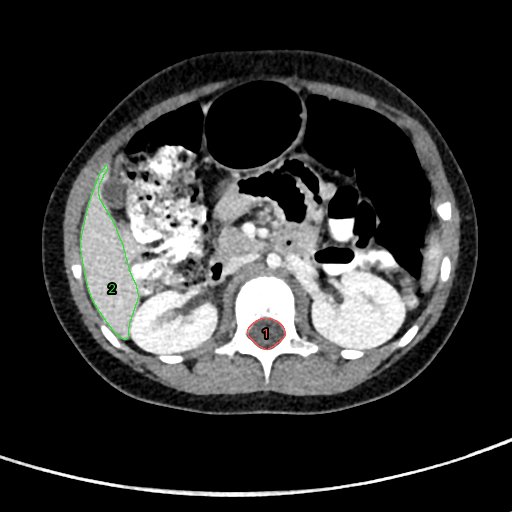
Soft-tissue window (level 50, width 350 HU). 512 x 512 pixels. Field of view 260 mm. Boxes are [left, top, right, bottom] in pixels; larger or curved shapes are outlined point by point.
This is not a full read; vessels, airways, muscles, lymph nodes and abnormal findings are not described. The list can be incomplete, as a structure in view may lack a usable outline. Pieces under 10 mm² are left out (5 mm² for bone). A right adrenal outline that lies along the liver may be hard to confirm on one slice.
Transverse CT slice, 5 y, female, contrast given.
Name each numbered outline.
1: spinal canal
2: liver
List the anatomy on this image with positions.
Spinal canal: [247, 318, 285, 349]
Liver: outline 105,165 107,170 98,187 99,198 123,244 138,293 126,339 111,329 94,304 87,287 80,251 88,202 98,175
Gallbladder: [100, 178, 125, 209]
Spleen: [423, 231, 442, 291]
Stomach: outline 251,78 274,79 296,91 302,103 301,134 285,154 265,167 250,171 226,169 217,165 206,149 205,111 220,93
Pancreas: [219, 226, 260, 255]
Duodenum: outline 217,248 225,255 231,256 231,258 222,268 223,281 215,285 210,281 208,277 208,267 210,260; [261, 239, 287, 256]
Small intestine: outline 122,218 127,231 139,246 135,256 131,261 129,260 126,243 118,227 118,222; outline 294,153 307,159 326,179 351,185 367,202 375,218 371,240 395,264 396,275 393,278 363,267 350,267 333,276 323,275 314,265 290,253 290,246 276,233 280,223 267,204 260,204 214,232 211,196 218,186 239,176 261,172
Large intestine: outline 196,99 202,108 203,153 195,174 203,187 211,246 202,278 195,285 168,287 143,294 132,269 142,247 128,225 128,185 115,174 114,164 121,149 144,124 167,110; outline 308,94 335,96 382,112 404,129 417,148 429,176 435,216 423,252 419,285 423,301 419,307 408,308 399,285 398,266 391,254 374,240 378,219 369,201 349,180 302,151 306,121 304,96
Right kidney: outline 169,290 175,290 183,297 178,311 180,314 185,314 204,303 213,304 217,310 216,325 211,336 192,349 172,354 150,353 141,348 131,337 132,322 145,300
Left kidney: outline 353,270 369,272 383,279 396,290 405,308 403,321 397,331 384,343 368,349 337,345 323,337 312,323 314,298 324,293 340,303 343,300 341,277
Skeleton: [73, 266, 80, 275]; [104, 329, 116, 343]; [163, 356, 179, 363]; outline 265,276 277,278 287,285 293,297 295,332 300,338 306,340 307,344 315,347 308,354 277,355 268,371 251,354 220,351 236,333 236,300 241,289 247,282 with a hole 265,315 276,319 285,330 284,338 268,350 258,347 246,334 250,324; [344, 350, 359, 358]; [401, 328, 415, 344]; [438, 204, 450, 218]; [442, 260, 449, 277]
Outer skin contour: outline 263,48 315,50 356,62 394,84 429,117 455,157 475,209 477,263 467,303 441,350 415,378 389,395 355,407 304,415 212,414 141,401 113,387 87,363 54,312 42,268 42,225 48,200 62,172 93,130 147,78 167,66 199,54